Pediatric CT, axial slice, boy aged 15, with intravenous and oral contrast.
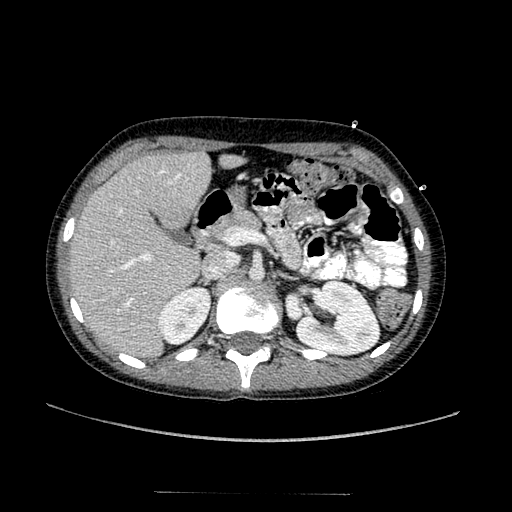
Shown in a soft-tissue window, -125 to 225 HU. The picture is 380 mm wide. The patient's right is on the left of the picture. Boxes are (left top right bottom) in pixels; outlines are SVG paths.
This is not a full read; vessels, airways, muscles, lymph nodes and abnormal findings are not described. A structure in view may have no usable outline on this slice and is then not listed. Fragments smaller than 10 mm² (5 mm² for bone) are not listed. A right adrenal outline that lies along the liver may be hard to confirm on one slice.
Anatomy:
Liver: outline M198 150L209 156L210 180L186 225L168 229L153 213L150 215L173 242L198 253L199 274L169 296L158 310L156 323L163 351L151 357L120 353L92 333L71 293V242L80 213L88 198L132 160L146 155Z; (219 153 247 168)
Right kidney: (159 287 210 344)
Gallbladder: outline M164 229L181 230L185 232L191 237L193 244L185 245L175 241L168 235Z
Duodenum: outline M217 188L225 189L236 207V212L222 222L210 234L205 244L199 249L195 244L192 232L194 217L204 197L210 191Z
Right adrenal gland: (195 278 208 286)
Pancreas: outline M242 210H247L251 212L259 220L261 225L257 230L249 229L240 223H231L217 231L224 223L231 218L235 217Z
Stomach: (229 184 245 203)
Spinal canal: (231 329 263 354)
Small intestine: outline M270 170L293 177L309 199H315L332 186L360 184L366 180L377 185L395 206L402 222V239L408 254L406 282L403 285L386 283L368 290L348 279H318L299 274L303 252L297 231L290 228L284 232L282 255L278 256L262 219L251 204L262 175Z
Left adrenal gland: (276 270 298 279)
Large intestine: outline M296 158H308L327 164H339L347 166L354 169L356 176L352 181L324 185L314 195L310 196L304 190L300 178L286 170L284 167L287 160Z; (376 287 412 333)
Left kidney: outline M330 280L344 282L355 288L373 312L380 335L370 348L358 353L336 355L311 346L296 336L297 323L286 315V297L290 293L296 294L318 320L332 326L336 320L325 309L322 300V287Z
Skeleton: (63 218 74 240); (70 298 83 321); outline M120 354L134 357L141 361L144 364V366L141 368H137L128 365L119 358Z; (176 348 196 361); (216 287 278 333); outline M266 347L269 349L268 358L264 361L258 362L255 365L250 376L249 385L247 387H243L241 384L240 371L236 363L226 357L227 351L229 349H232L243 356H248L259 349H263Z; (301 349 326 360); (370 342 389 357); (390 188 403 203); (413 290 422 313); (414 228 423 249)
Outer skin contour: outline M182 116L296 118L350 124L378 139L393 153L420 187L433 210L445 250V282L439 310L421 345L400 368L372 387L332 399L216 402L164 397L126 387L103 376L79 356L56 320L46 285V250L56 210L78 173L116 134L140 122Z